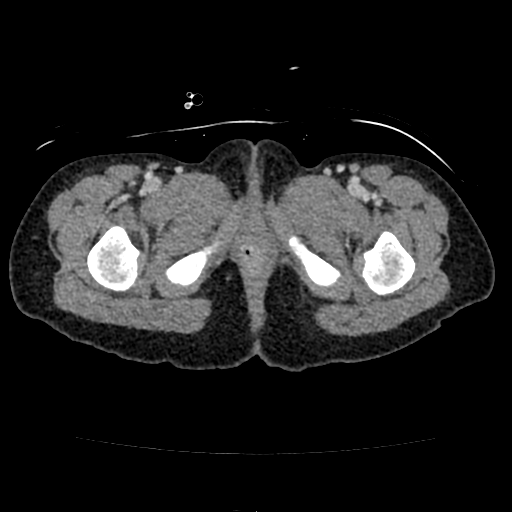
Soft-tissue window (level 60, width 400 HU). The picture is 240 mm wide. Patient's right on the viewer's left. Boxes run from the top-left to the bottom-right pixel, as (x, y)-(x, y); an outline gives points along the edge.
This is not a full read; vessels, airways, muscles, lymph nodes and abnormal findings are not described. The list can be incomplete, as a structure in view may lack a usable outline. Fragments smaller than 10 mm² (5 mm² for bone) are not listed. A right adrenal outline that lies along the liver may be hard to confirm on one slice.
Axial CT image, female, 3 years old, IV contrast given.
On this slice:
- Right proximal femur: outline (113, 227) (120, 227) (138, 251) (135, 279) (130, 286) (122, 290) (112, 289) (99, 283) (90, 273) (87, 264) (91, 249)
- Rectum: outline (244, 243) (258, 246) (266, 254) (265, 267) (261, 275) (258, 277) (252, 277) (247, 272) (240, 259) (239, 247)
- Left proximal femur: outline (384, 232) (388, 232) (395, 238) (412, 259) (414, 267) (411, 275) (401, 286) (393, 291) (380, 294) (375, 292) (364, 279) (364, 253) (374, 247)
- Other bones: outline (205, 250) (207, 251) (207, 254) (204, 265) (198, 276) (192, 282) (188, 284) (180, 284) (175, 283) (169, 279) (166, 273) (171, 266) (186, 256); outline (292, 238) (295, 238) (308, 251) (322, 259) (338, 272) (336, 279) (332, 283) (328, 285) (321, 285) (316, 283) (309, 276) (304, 264) (290, 244) (290, 240)
- Skin surface: outline (239, 138) (275, 141) (308, 162) (339, 154) (367, 152) (406, 156) (429, 165) (455, 189) (485, 239) (493, 263) (493, 282) (489, 291) (429, 334) (397, 351) (365, 361) (298, 371) (255, 361) (208, 370) (132, 361) (79, 343) (29, 316) (18, 306) (9, 278) (12, 242) (32, 200) (56, 171) (81, 158) (118, 152) (152, 152) (191, 160) (224, 142)